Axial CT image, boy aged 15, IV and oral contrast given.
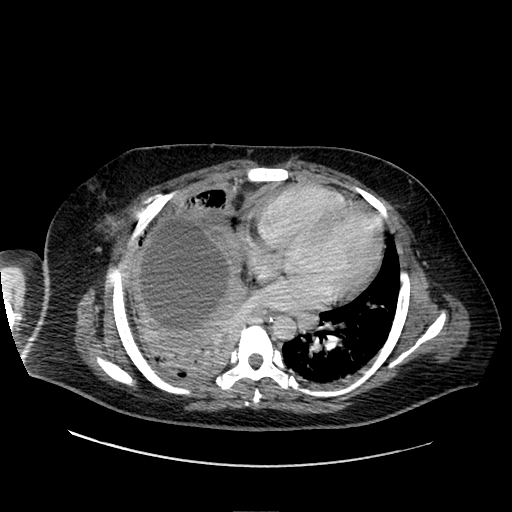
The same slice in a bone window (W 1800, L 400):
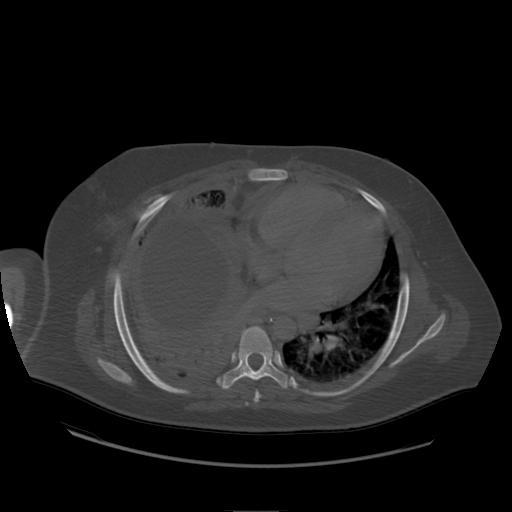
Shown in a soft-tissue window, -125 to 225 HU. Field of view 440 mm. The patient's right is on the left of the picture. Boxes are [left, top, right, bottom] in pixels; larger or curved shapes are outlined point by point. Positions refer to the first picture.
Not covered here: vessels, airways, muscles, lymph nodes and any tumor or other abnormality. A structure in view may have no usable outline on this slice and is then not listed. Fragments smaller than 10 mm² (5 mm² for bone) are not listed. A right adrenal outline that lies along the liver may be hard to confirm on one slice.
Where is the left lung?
Outline 390,237 399,262 399,288 391,326 383,344 358,369 330,381 308,379 289,367 284,361 282,347 294,338 298,337 306,346 309,357 329,352 343,344 341,331 345,324 321,319 320,315 348,304 367,288 382,265.
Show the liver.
Outline 167,214 186,214 209,225 225,243 236,268 235,296 227,315 212,330 188,339 171,339 153,332 140,317 135,299 133,274 136,260 152,228.
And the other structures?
- Right lung: [210, 191, 221, 204]
- Heart: outline 296,183 334,188 349,198 372,206 383,229 381,256 368,283 339,305 300,314 273,309 262,301 258,284 247,266 244,237 246,214 252,204 270,190
- Spinal canal: outline 254,353 258,353 262,357 262,363 257,367 251,366 248,363 248,357
- Esophagus: outline 269,310 274,311 278,314 274,321 268,325 265,323 263,315 265,312
- Bones: outline 98,358 117,366 131,378 131,381 127,383 112,377 99,364; outline 115,271 120,274 124,312 131,336 138,351 153,372 163,382 174,388 184,389 187,391 187,393 175,393 158,387 142,373 126,351 117,329 113,311 114,286 110,275; outline 170,194 172,195 171,197 149,220 141,231 135,236 134,234 137,229 139,221 138,215 155,200 158,195 163,196; outline 251,326 258,326 265,332 271,348 279,352 282,367 273,360 271,362 272,364 285,374 288,379 292,376 297,384 296,388 289,384 286,387 282,387 269,376 264,376 256,380 242,377 227,389 222,388 217,383 217,378 221,378 238,364 239,360 237,358 232,361 231,354 234,351 236,353 238,352 242,330 with a hole 254,352 259,353 263,357 263,363 255,371 248,363 248,356; outline 257,168 285,170 287,173 287,177 281,180 259,181 250,179 248,175 249,172; [254, 390, 260, 402]; outline 403,274 407,276 410,286 407,312 400,334 395,344 380,365 360,384 343,393 326,396 314,395 303,391 307,390 310,392 334,392 346,389 362,378 374,365 392,329 396,315 398,297 403,285 403,281 401,278; outline 357,188 367,192 377,199 385,208 385,215 367,201 357,190; outline 442,314 445,315 445,318 440,330 433,337 420,343 399,362 390,367 390,364 392,362 415,345 429,327
- Skin surface: outline 203,143 346,148 388,160 416,178 447,216 483,279 499,315 499,332 493,350 476,383 390,419 362,427 226,431 138,419 34,377 22,360 4,308 0,282 1,250 41,250 50,222 63,200 99,168 124,152 147,146